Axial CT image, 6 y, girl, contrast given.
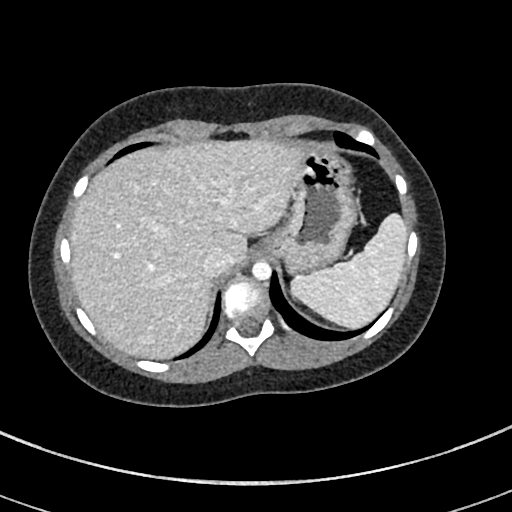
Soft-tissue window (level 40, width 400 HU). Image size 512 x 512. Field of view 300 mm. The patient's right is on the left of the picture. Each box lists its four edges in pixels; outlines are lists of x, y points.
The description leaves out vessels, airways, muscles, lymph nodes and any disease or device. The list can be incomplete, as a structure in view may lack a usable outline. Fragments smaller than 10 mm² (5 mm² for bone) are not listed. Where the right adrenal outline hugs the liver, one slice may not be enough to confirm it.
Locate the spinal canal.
Outline (244, 316) (253, 316) (259, 320) (260, 329) (256, 335) (252, 337) (245, 337) (239, 334) (237, 331) (237, 323).
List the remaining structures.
- Liver: outline (232, 140) (271, 141) (302, 150) (283, 214) (271, 227) (248, 233) (245, 257) (215, 277) (203, 328) (190, 346) (167, 359) (143, 359) (119, 350) (93, 325) (75, 287) (72, 223) (90, 181) (103, 169) (134, 156) (191, 144)
- Right lung: left=123, top=147, right=134, bottom=152; outline (216, 308) (218, 310) (218, 314) (216, 317) (216, 322) (213, 330) (205, 342) (199, 345) (201, 340) (207, 334) (211, 327) (213, 318) (215, 316)
- Stomach: outline (311, 148) (336, 152) (351, 165) (357, 221) (349, 231) (343, 252) (335, 261) (314, 271) (292, 275) (280, 257) (262, 253) (252, 246) (290, 215) (298, 165) (302, 155)
- Left lung: outline (274, 276) (277, 279) (277, 283) (285, 301) (304, 320) (324, 330) (330, 330) (332, 332) (349, 332) (352, 333) (352, 335) (342, 339) (318, 339) (306, 335) (290, 326) (281, 313) (274, 306) (270, 297) (270, 285); outline (337, 132) (345, 134) (356, 142) (359, 142) (369, 147) (371, 151) (368, 152) (363, 149) (342, 147) (336, 142) (334, 137) (334, 135)
- Left adrenal gland: left=286, top=289, right=301, bottom=304
- Spleen: outline (393, 212) (405, 224) (405, 256) (395, 291) (371, 321) (350, 329) (325, 318) (292, 291) (290, 282) (296, 276) (344, 264) (361, 253) (382, 221)
- Skeleton: left=60, top=239, right=70, bottom=262; left=74, top=177, right=87, bottom=196; left=77, top=309, right=94, bottom=333; left=138, top=361, right=167, bottom=372; outline (235, 284) (246, 284) (252, 290) (254, 290) (256, 293) (256, 300) (252, 306) (243, 311) (235, 309) (232, 312) (231, 317) (226, 312) (225, 293) (232, 285); outline (266, 320) (270, 322) (273, 327) (273, 330) (271, 334) (261, 342) (252, 355) (240, 344) (226, 337) (228, 330) (232, 327) (242, 338) (255, 338) (260, 334) (264, 322); left=282, top=321, right=288, bottom=329; left=357, top=130, right=373, bottom=144; outline (389, 309) (391, 309) (392, 311) (387, 323) (375, 334) (369, 337) (365, 337) (364, 336) (369, 329); left=395, top=176, right=406, bottom=193; left=408, top=233, right=416, bottom=256
- Outer skin contour: outline (275, 82) (316, 84) (363, 102) (392, 128) (429, 177) (443, 219) (445, 266) (435, 306) (421, 333) (398, 358) (382, 369) (355, 381) (316, 391) (263, 393) (210, 405) (162, 407) (117, 399) (89, 386) (63, 362) (48, 340) (34, 311) (28, 284) (32, 229) (44, 194) (64, 157) (100, 116) (140, 94) (179, 86) (248, 86)